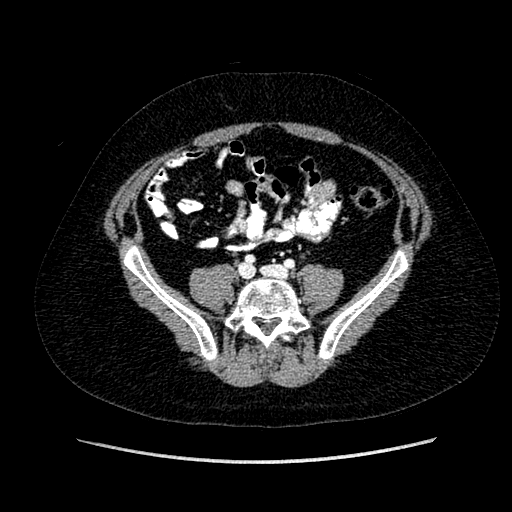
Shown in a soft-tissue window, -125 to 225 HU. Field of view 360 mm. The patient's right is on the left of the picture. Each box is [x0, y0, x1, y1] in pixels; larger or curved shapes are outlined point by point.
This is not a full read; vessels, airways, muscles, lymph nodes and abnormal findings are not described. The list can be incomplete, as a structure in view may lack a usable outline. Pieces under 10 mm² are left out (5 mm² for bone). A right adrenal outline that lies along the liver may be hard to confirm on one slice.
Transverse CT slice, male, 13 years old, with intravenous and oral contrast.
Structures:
| Label | Position |
|---|---|
| Small bowel | outline 185,148 200,149 203,150 204,153 199,157 189,158 179,166 171,168 168,171 169,181 163,181 161,183 164,190 164,201 166,205 175,208 177,211 176,228 178,238 175,238 167,234 161,228 156,216 148,204 145,196 145,188 156,170 168,158; [178, 197, 204, 214]; [192, 237, 218, 250]; outline 237,139 243,142 246,148 245,155 243,157 234,157 229,155 222,161 221,169 215,169 212,161 217,155 220,147 226,142; outline 256,154 265,157 267,173 292,194 285,217 298,205 297,200 303,196 309,180 301,160 314,161 323,179 334,181 342,204 327,234 316,242 304,235 292,236 283,242 267,241 250,251 227,251 223,248 224,244 240,245 246,241 247,236 243,233 226,234 236,206 226,182 249,179 252,175 251,161 |
| Large bowel | [273, 165, 300, 187]; [348, 184, 393, 212] |
| Bone | outline 134,246 137,248 146,269 154,281 168,295 196,313 205,322 215,344 216,354 213,358 208,359 203,355 198,339 189,324 160,299 124,264 124,258 128,250; outline 257,280 281,280 289,286 298,300 297,309 309,326 297,332 291,330 279,333 266,345 255,335 248,333 242,324 235,332 226,325 226,320 236,309 235,303 243,289 with a hole 255,315 264,318 278,316 282,320 266,336 258,325 251,320; outline 398,251 403,253 407,267 349,323 339,337 332,355 327,358 320,356 324,335 331,323 342,312 361,299 381,281 |
| Body surface (skin) | outline 220,72 311,72 334,76 361,86 385,101 422,136 477,224 493,260 499,285 499,314 493,339 478,367 463,383 415,408 370,421 300,429 224,429 159,423 115,409 86,394 54,364 36,324 36,278 52,237 86,173 109,138 148,102 182,82 |